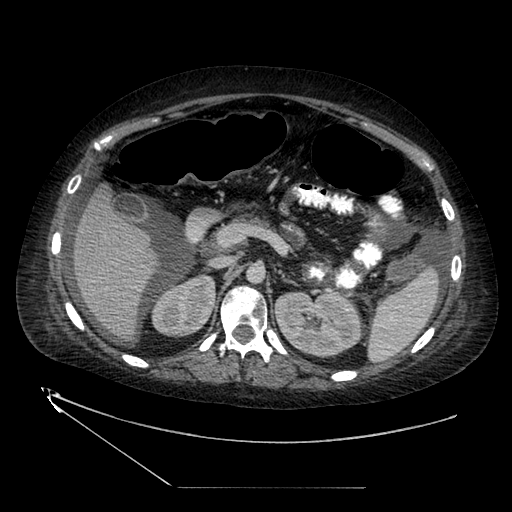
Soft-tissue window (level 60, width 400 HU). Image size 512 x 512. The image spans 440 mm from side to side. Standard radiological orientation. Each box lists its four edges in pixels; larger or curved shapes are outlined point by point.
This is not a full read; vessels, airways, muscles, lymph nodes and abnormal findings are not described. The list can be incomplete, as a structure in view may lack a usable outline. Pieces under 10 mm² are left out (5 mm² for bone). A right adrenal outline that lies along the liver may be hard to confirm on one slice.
Transverse CT slice, 16-year-old male, with intravenous and oral contrast.
Structures:
- Spinal canal: left=232, top=325, right=253, bottom=343
- Liver: outline (102, 181) (111, 191) (110, 211) (150, 238) (151, 249) (159, 262) (139, 298) (136, 332) (131, 343) (114, 338) (101, 326) (84, 302) (75, 276) (73, 246) (76, 229) (90, 195)
- Gallbladder: left=111, top=192, right=148, bottom=221
- Spleen: outline (429, 268) (432, 268) (437, 275) (437, 292) (426, 322) (414, 338) (398, 352) (381, 361) (370, 361) (368, 343) (379, 304)
- Pancreas: outline (245, 215) (254, 215) (266, 219) (270, 222) (270, 226) (258, 223) (247, 223) (233, 220) (235, 217)
- Duodenum: outline (196, 207) (206, 207) (217, 210) (221, 212) (225, 217) (209, 228) (197, 242) (192, 243) (186, 235) (184, 223) (187, 215)
- Small intestine: left=278, top=221, right=307, bottom=250; outline (302, 180) (365, 201) (379, 200) (397, 191) (403, 199) (405, 211) (392, 221) (384, 239) (383, 255) (362, 282) (352, 289) (335, 285) (309, 286) (302, 278) (301, 265) (307, 260) (321, 258) (331, 259) (336, 264) (345, 262) (361, 240) (365, 218) (360, 213) (342, 216) (328, 209) (317, 210) (302, 205) (293, 205) (287, 209) (282, 200) (285, 189)
- Large intestine: outline (265, 109) (281, 111) (289, 122) (289, 132) (283, 145) (255, 169) (217, 183) (185, 183) (174, 187) (124, 189) (111, 176) (110, 165) (119, 146) (142, 132) (186, 117) (215, 119) (228, 112); outline (334, 119) (348, 123) (400, 153) (406, 166) (402, 183) (376, 197) (346, 193) (323, 183) (310, 166) (310, 142) (321, 124); left=386, top=254, right=423, bottom=281
- Right kidney: outline (204, 274) (210, 275) (215, 281) (215, 302) (206, 322) (198, 330) (180, 337) (171, 337) (157, 331) (152, 323) (151, 314) (160, 296) (168, 289) (182, 284) (194, 276)
- Left kidney: outline (289, 292) (307, 294) (313, 301) (327, 293) (337, 293) (349, 300) (359, 319) (358, 341) (328, 357) (312, 355) (296, 348) (280, 329) (274, 311) (275, 301)
- Bones: left=51, top=232, right=61, bottom=254; outline (67, 303) (71, 304) (81, 319) (84, 326) (83, 329) (80, 329) (70, 319) (65, 308) (65, 305); outline (78, 175) (81, 178) (79, 184) (72, 193) (69, 193) (67, 190) (68, 184) (71, 179); left=94, top=135, right=112, bottom=149; outline (124, 354) (140, 358) (147, 364) (147, 366) (140, 367) (128, 363) (122, 357); outline (212, 334) (215, 334) (215, 338) (209, 348) (205, 351) (201, 351) (199, 348) (202, 342); outline (240, 286) (255, 290) (262, 296) (266, 310) (266, 329) (271, 329) (276, 334) (286, 351) (285, 354) (280, 353) (271, 344) (265, 330) (262, 335) (263, 339) (272, 349) (268, 361) (264, 361) (261, 354) (255, 350) (246, 352) (242, 357) (239, 351) (228, 349) (226, 346) (223, 354) (220, 354) (220, 345) (226, 340) (221, 320) (221, 306) (229, 292) with a hole (240, 323) (250, 325) (256, 334) (246, 344) (241, 344) (231, 335) (234, 328); left=332, top=370, right=356, bottom=381; outline (430, 328) (434, 329) (433, 335) (422, 347) (412, 352) (411, 349) (414, 344); left=423, top=159, right=432, bottom=169; left=441, top=199, right=454, bottom=220; left=451, top=256, right=461, bottom=280
- Skin surface: outline (234, 64) (316, 70) (369, 86) (416, 116) (448, 153) (485, 224) (498, 294) (493, 333) (479, 356) (459, 373) (427, 389) (380, 403) (307, 409) (246, 409) (137, 391) (55, 361) (28, 340) (16, 306) (18, 260) (36, 196) (63, 150) (87, 122) (137, 88) (187, 70)